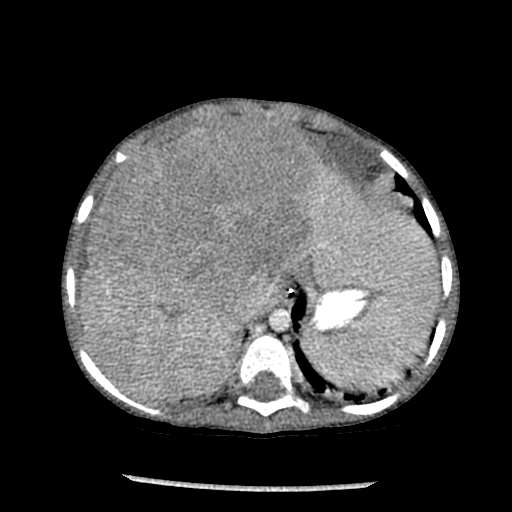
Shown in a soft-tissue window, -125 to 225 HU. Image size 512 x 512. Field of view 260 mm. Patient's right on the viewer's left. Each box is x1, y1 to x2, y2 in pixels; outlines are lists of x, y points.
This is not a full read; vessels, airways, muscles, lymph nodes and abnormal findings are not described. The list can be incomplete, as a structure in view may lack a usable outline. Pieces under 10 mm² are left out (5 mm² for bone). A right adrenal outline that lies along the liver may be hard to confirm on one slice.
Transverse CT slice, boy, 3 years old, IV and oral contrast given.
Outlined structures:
The liver is at outline [248, 119, 285, 121, 306, 128, 316, 136, 332, 159, 382, 201, 416, 220, 438, 263, 439, 295, 435, 315, 428, 333, 416, 332, 402, 306, 384, 293, 372, 294, 358, 286, 322, 288, 300, 276, 294, 277, 249, 322, 227, 377, 216, 391, 182, 407, 159, 407, 117, 387, 87, 346, 82, 326, 80, 286, 90, 226, 108, 182, 128, 158, 191, 128]. Vertebral canal: outline [264, 371, 270, 372, 275, 375, 280, 382, 281, 392, 279, 396, 274, 400, 257, 400, 253, 397, 250, 391, 250, 381, 252, 377, 255, 374]. Esophagus: outline [296, 280, 301, 285, 301, 291, 298, 297, 290, 305, 276, 304, 275, 302, 281, 290, 288, 283]. Left lung at x1=292 y1=294 x2=305 y2=326; outline [296, 348, 298, 348, 301, 351, 313, 370, 323, 379, 324, 388, 322, 391, 317, 391, 304, 375, 296, 360]; outline [397, 175, 399, 175, 405, 181, 420, 202, 421, 207, 423, 209, 423, 213, 429, 225, 429, 230, 426, 230, 414, 215, 414, 198, 396, 189, 395, 177]. The spleen is at outline [382, 295, 393, 301, 405, 317, 410, 332, 407, 357, 399, 371, 384, 383, 362, 389, 340, 387, 310, 362, 301, 341, 307, 334, 331, 334, 345, 330]. Stomach: outline [339, 287, 358, 288, 367, 291, 370, 296, 366, 305, 354, 319, 342, 327, 328, 331, 318, 331, 314, 329, 309, 324, 309, 321, 319, 296, 326, 290]. Bone: x1=67 y1=269 x2=74 y2=305; x1=77 y1=196 x2=92 y2=221; outline [82, 352, 84, 352, 89, 357, 101, 374, 120, 394, 136, 404, 139, 404, 152, 410, 157, 410, 157, 412, 152, 414, 148, 411, 131, 405, 107, 390, 96, 380, 84, 365, 81, 356]; x1=118 y1=154 x2=123 y2=160; outline [287, 396, 291, 397, 294, 400, 301, 400, 304, 406, 306, 404, 307, 405, 307, 410, 304, 411, 297, 405, 291, 405, 278, 408, 267, 415, 264, 415, 256, 409, 242, 405, 238, 402, 240, 397, 244, 397, 249, 400, 252, 399, 260, 403, 268, 403]; outline [263, 336, 269, 336, 277, 340, 288, 354, 287, 357, 290, 361, 289, 381, 291, 384, 289, 388, 282, 383, 280, 377, 277, 376, 269, 367, 260, 369, 246, 382, 242, 380, 241, 366, 243, 359, 251, 344]; outline [391, 396, 395, 398, 388, 406, 370, 414, 356, 414, 345, 410, 345, 408, 348, 406, 370, 404]; x1=381 y1=150 x2=407 y2=176; x1=423 y1=199 x2=439 y2=235; x1=427 y1=321 x2=445 y2=362; x1=442 y1=258 x2=452 y2=294. Body surface (skin) at outline [222, 97, 296, 102, 335, 114, 395, 148, 417, 173, 435, 202, 457, 260, 457, 318, 449, 345, 433, 375, 416, 394, 387, 414, 352, 426, 277, 433, 180, 427, 143, 419, 120, 409, 93, 387, 78, 366, 64, 326, 61, 271, 70, 224, 82, 194, 107, 155, 131, 132, 182, 106].